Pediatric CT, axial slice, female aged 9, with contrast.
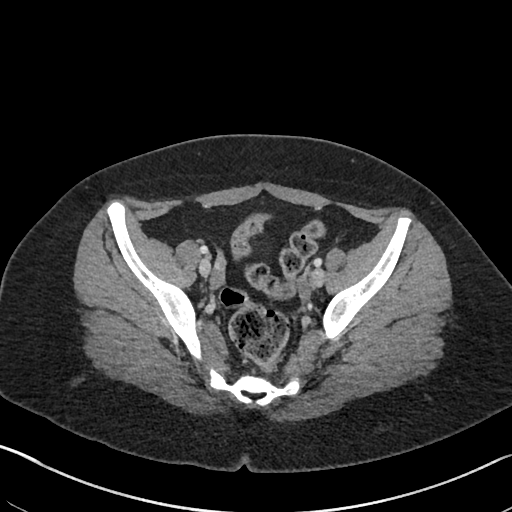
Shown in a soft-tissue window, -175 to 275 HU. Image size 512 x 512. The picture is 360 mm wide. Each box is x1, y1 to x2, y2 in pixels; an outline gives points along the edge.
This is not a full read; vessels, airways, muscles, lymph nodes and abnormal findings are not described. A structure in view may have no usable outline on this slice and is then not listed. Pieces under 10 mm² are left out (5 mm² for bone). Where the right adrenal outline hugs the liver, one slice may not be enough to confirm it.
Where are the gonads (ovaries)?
Outline [214, 269, 220, 269, 222, 271, 223, 283, 218, 288, 211, 290, 210, 279, 211, 273]; outline [302, 279, 305, 279, 307, 281, 310, 288, 310, 297, 306, 301, 300, 297, 298, 291, 298, 283].
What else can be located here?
- Large intestine: outline [225, 286, 235, 286, 244, 289, 249, 294, 252, 300, 234, 308, 228, 308, 224, 306, 219, 299, 219, 293]; outline [252, 214, 266, 214, 271, 216, 264, 222, 262, 231, 253, 233, 250, 236, 250, 253, 243, 259, 235, 261, 232, 258, 230, 250, 230, 238, 239, 224, 245, 218]; outline [316, 218, 324, 224, 325, 232, 317, 240, 317, 251, 306, 260, 304, 266, 297, 273, 295, 281, 296, 293, 290, 298, 276, 299, 253, 287, 244, 273, 244, 265, 249, 262, 266, 264, 269, 268, 269, 273, 284, 282, 286, 278, 279, 261, 280, 252, 290, 246, 289, 238, 293, 232, 299, 231, 308, 222]
- Rectum: outline [251, 304, 260, 304, 274, 310, 284, 316, 289, 323, 287, 342, 275, 367, 268, 373, 260, 370, 251, 359, 244, 356, 233, 344, 229, 335, 228, 325, 231, 317, 239, 308]
- Skeleton: outline [114, 202, 118, 202, 124, 207, 126, 229, 133, 248, 142, 263, 156, 277, 178, 287, 189, 300, 195, 315, 195, 331, 200, 350, 198, 358, 190, 352, 185, 342, 174, 331, 155, 296, 140, 281, 124, 259, 107, 212, 107, 209]; outline [211, 370, 219, 374, 223, 378, 225, 383, 229, 386, 232, 386, 243, 377, 251, 376, 254, 378, 260, 378, 279, 389, 284, 388, 294, 380, 298, 383, 298, 388, 295, 393, 285, 393, 276, 396, 268, 403, 263, 405, 258, 403, 257, 401, 262, 399, 266, 395, 265, 391, 252, 392, 246, 389, 241, 389, 240, 393, 250, 400, 248, 402, 245, 402, 239, 400, 226, 389, 217, 389, 213, 387, 211, 385]; outline [401, 217, 408, 218, 410, 221, 397, 261, 389, 277, 334, 338, 328, 337, 323, 324, 323, 317, 329, 303, 339, 292, 356, 284, 374, 268, 390, 242, 398, 219]
- Outer skin contour: outline [226, 134, 303, 136, 349, 146, 401, 170, 435, 194, 511, 283, 510, 409, 444, 441, 384, 461, 319, 473, 264, 475, 247, 469, 222, 473, 187, 464, 165, 465, 125, 455, 77, 437, 1, 398, 1, 272, 28, 231, 72, 187, 99, 170, 179, 142]